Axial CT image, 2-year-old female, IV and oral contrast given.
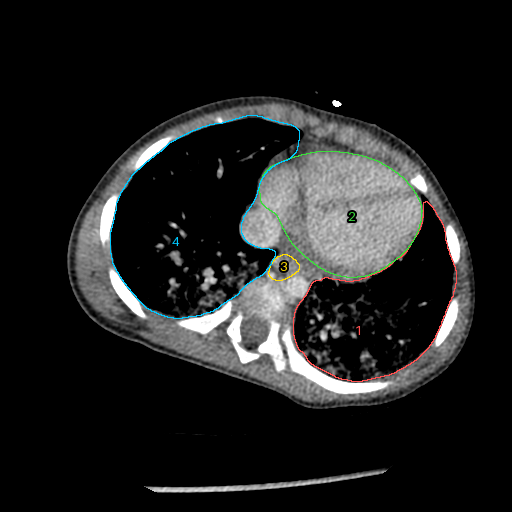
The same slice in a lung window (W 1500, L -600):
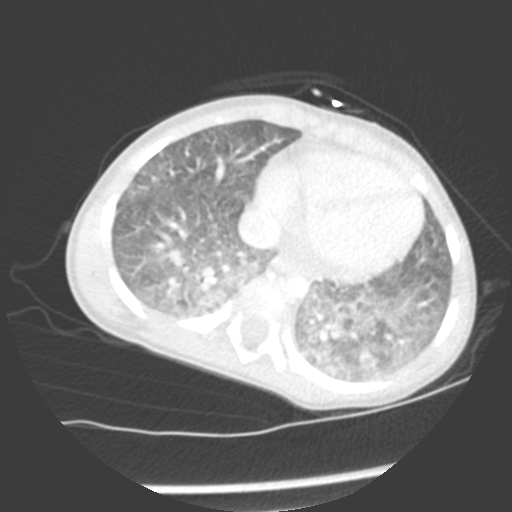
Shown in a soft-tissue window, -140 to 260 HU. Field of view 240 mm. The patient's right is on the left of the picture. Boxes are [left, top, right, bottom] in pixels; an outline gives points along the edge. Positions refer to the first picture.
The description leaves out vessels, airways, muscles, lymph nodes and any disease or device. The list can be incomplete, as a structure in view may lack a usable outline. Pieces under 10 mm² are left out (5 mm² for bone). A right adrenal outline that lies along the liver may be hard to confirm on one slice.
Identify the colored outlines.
1: left lung
2: heart
3: esophagus
4: right lung
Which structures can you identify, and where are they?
Spinal canal: [240, 316, 269, 346]
Right lung: outline 246,115 291,124 299,130 296,152 267,171 241,223 241,232 249,243 272,249 275,256 262,275 213,311 182,318 151,311 130,291 112,263 110,231 120,192 131,175 169,142 202,126
Left lung: outline 425,201 433,207 443,224 456,270 453,296 429,347 416,360 396,372 362,381 341,379 311,364 298,349 293,335 295,309 311,283 324,277 358,280 388,266 407,250 418,232
Heart: outline 316,151 348,152 377,160 402,176 416,193 422,210 418,231 408,248 379,271 346,277 318,267 291,243 277,216 261,203 259,184 270,166
Esophagus: [268, 254, 299, 280]
Bones: outline 114,196 116,197 116,199 113,217 108,232 108,238 103,242 99,236 101,213 107,201; outline 113,271 117,274 127,289 137,300 140,309 143,312 143,316 140,316 135,313 118,295 110,279 110,273; outline 164,138 170,139 163,147 141,165 137,166 135,164 138,158 147,148; outline 228,302 231,303 229,315 223,321 221,321 206,333 192,330 181,324 183,321 188,320 190,318 200,318 205,315 213,314 216,311 220,310; outline 238,316 241,319 239,326 240,340 237,342 237,344 246,352 258,355 255,359 252,359 245,363 243,363 240,360 238,353 232,342 232,338 227,332 232,321; outline 272,322 275,322 279,325 277,331 277,342 280,347 285,364 283,369 279,371 276,368 275,357 270,353 263,353 258,349 259,346 267,339 272,326; outline 287,329 290,333 290,339 294,351 309,365 323,374 343,382 379,382 385,385 376,390 367,392 338,393 326,389 302,374 293,371 290,365 288,347 282,339 282,336; [411, 175, 426, 191]; [436, 301, 458, 345]; [446, 226, 459, 261]
Skin surface: outline 252,96 294,100 379,126 410,146 441,186 469,250 474,279 473,316 465,342 456,357 444,371 419,389 378,405 333,409 305,407 263,387 120,337 96,323 78,302 68,276 68,243 81,208 106,171 130,146 163,122 206,104